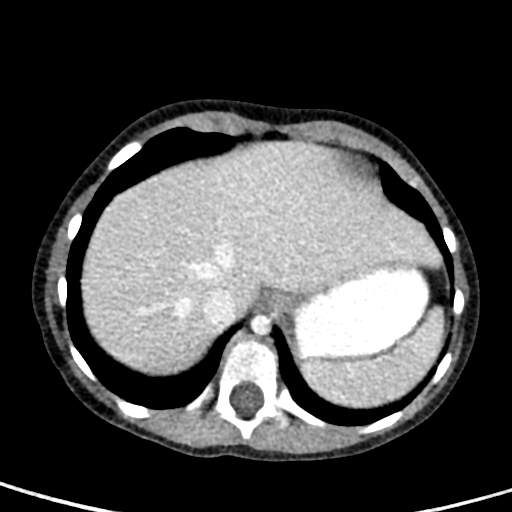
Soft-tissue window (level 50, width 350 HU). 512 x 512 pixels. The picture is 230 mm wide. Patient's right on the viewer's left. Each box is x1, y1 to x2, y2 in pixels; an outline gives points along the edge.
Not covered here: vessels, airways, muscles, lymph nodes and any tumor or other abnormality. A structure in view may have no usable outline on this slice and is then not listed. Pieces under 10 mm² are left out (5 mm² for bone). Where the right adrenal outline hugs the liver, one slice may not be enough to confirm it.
Axial CT image, 5 y, girl, contrast given.
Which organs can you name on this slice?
Right lung, liver, esophagus, left lung, stomach and spleen.
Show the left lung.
Outline [277, 335, 281, 337, 297, 375, 307, 389, 318, 399, 338, 410, 354, 414, 373, 414, 389, 408, 394, 409, 373, 421, 353, 425, 333, 423, 311, 413, 294, 398, 282, 375]; outline [383, 163, 385, 163, 404, 184, 417, 192, 429, 207, 441, 231, 449, 264, 447, 263, 445, 255, 426, 224, 392, 200, 384, 190, 384, 186, 382, 184, 382, 171, 380, 168].
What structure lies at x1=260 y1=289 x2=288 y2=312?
Esophagus.
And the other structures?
Right lung: outline [175, 128, 202, 134, 222, 134, 229, 137, 231, 143, 219, 151, 167, 165, 115, 193, 91, 229, 77, 280, 80, 315, 90, 341, 103, 356, 123, 370, 146, 379, 177, 379, 197, 370, 215, 348, 222, 345, 215, 371, 197, 395, 181, 405, 149, 407, 130, 401, 107, 387, 75, 345, 68, 324, 66, 273, 70, 249, 99, 188, 150, 140]
Liver: outline [266, 141, 303, 142, 347, 154, 359, 173, 379, 184, 383, 197, 390, 204, 425, 227, 441, 254, 441, 265, 438, 268, 381, 265, 304, 294, 264, 286, 242, 317, 218, 333, 194, 363, 176, 373, 143, 372, 112, 356, 88, 325, 82, 295, 84, 260, 107, 205, 121, 193, 161, 172, 221, 156, 245, 143]
Stomach: outline [385, 267, 412, 267, 425, 278, 427, 304, 414, 327, 389, 350, 372, 357, 329, 360, 302, 356, 294, 324, 298, 303, 355, 276]
Spleen: outline [435, 306, 442, 309, 444, 316, 441, 345, 426, 372, 400, 396, 373, 406, 343, 405, 319, 393, 302, 373, 305, 358, 351, 362, 387, 353, 406, 338]
Bones: x1=58 y1=277 x2=66 y2=304; x1=68 y1=214 x2=81 y2=238; outline [73, 347, 79, 353, 87, 365, 93, 378, 88, 376, 75, 361, 71, 351]; x1=109 y1=143 x2=140 y2=168; x1=119 y1=402 x2=148 y2=417; x1=188 y1=389 x2=208 y2=409; outline [251, 342, 264, 346, 274, 356, 275, 398, 278, 399, 286, 390, 296, 405, 321, 421, 322, 425, 308, 423, 290, 410, 276, 406, 275, 410, 280, 415, 263, 417, 251, 430, 249, 437, 245, 438, 235, 424, 221, 416, 216, 406, 220, 395, 220, 382, 228, 360, 238, 344] with a hole [247, 379, 254, 381, 264, 393, 264, 405, 251, 421, 239, 420, 229, 404, 229, 393, 238, 383]; x1=363 y1=412 x2=401 y2=432; x1=434 y1=354 x2=451 y2=381; x1=444 y1=228 x2=455 y2=251; x1=454 y1=290 x2=463 y2=313
Skin surface: outline [198, 99, 333, 109, 366, 118, 391, 132, 413, 153, 451, 207, 475, 263, 479, 286, 477, 330, 466, 364, 446, 398, 432, 414, 409, 431, 371, 450, 330, 461, 268, 463, 237, 457, 197, 457, 173, 451, 105, 421, 76, 397, 60, 375, 46, 349, 32, 304, 32, 271, 43, 235, 76, 180, 124, 129, 158, 108]